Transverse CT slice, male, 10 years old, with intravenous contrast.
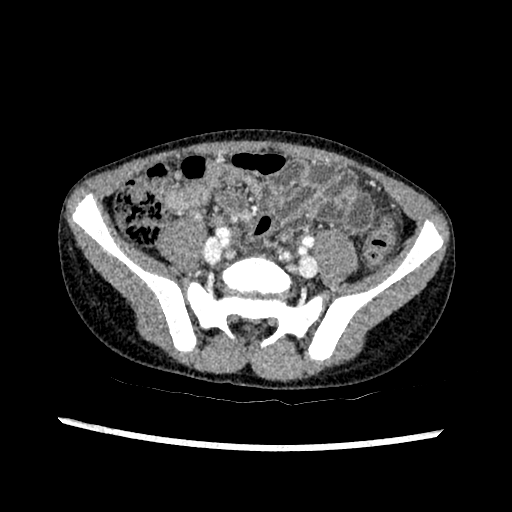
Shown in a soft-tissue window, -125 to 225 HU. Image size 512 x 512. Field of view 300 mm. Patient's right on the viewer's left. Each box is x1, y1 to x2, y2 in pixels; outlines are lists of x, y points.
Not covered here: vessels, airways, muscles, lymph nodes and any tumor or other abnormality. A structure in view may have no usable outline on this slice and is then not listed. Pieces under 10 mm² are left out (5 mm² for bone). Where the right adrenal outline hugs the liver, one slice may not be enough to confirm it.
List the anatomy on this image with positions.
[{"structure": "small intestine", "location": ["outline [238, 152, 272, 152, 288, 159, 326, 162, 350, 170, 359, 185, 370, 194, 373, 208, 379, 215, 378, 225, 362, 235, 355, 235, 337, 222, 318, 218, 301, 229, 288, 231, 276, 223, 272, 214, 259, 211, 253, 192, 241, 180, 232, 184, 221, 180, 220, 187, 246, 199, 251, 214, 247, 221, 212, 198, 187, 209, 169, 209, 166, 206, 168, 190, 178, 189, 184, 184, 175, 176, 183, 158, 200, 155, 224, 162]"]},
{"structure": "large intestine", "location": ["outline [169, 159, 175, 160, 178, 167, 166, 180, 162, 235, 152, 245, 136, 243, 129, 239, 118, 225, 114, 213, 115, 196, 126, 180, 140, 175, 147, 167, 156, 162, 164, 162]", "outline [265, 213, 269, 214, 272, 217, 273, 227, 271, 231, 263, 238, 257, 241, 251, 241, 248, 238, 259, 218]", "x1=362 y1=214 x2=395 y2=265"]},
{"structure": "skeleton", "location": ["outline [89, 194, 93, 197, 103, 222, 120, 251, 144, 271, 171, 280, 180, 289, 195, 336, 195, 344, 190, 350, 183, 351, 174, 345, 159, 300, 149, 286, 73, 220, 72, 215, 78, 204]", "outline [192, 282, 199, 284, 216, 301, 228, 297, 278, 300, 291, 308, 296, 308, 319, 296, 322, 299, 322, 308, 302, 336, 286, 332, 274, 342, 262, 346, 262, 342, 278, 328, 279, 323, 275, 317, 249, 318, 237, 313, 228, 314, 226, 323, 233, 337, 217, 326, 204, 327, 200, 324, 187, 298, 187, 290]", "x1=223 y1=258 x2=290 y2=293", "outline [427, 220, 433, 224, 441, 237, 441, 246, 418, 266, 361, 306, 350, 318, 329, 357, 322, 360, 312, 358, 308, 348, 331, 304, 337, 298, 366, 292, 387, 279, 405, 259]"]},
{"structure": "outer skin contour", "location": ["outline [247, 128, 300, 132, 353, 148, 423, 189, 449, 217, 455, 243, 455, 268, 447, 303, 422, 345, 391, 371, 356, 385, 318, 390, 262, 390, 205, 382, 146, 367, 120, 356, 89, 330, 74, 308, 64, 285, 58, 251, 60, 212, 71, 188, 92, 170, 142, 150, 207, 132]"]}]